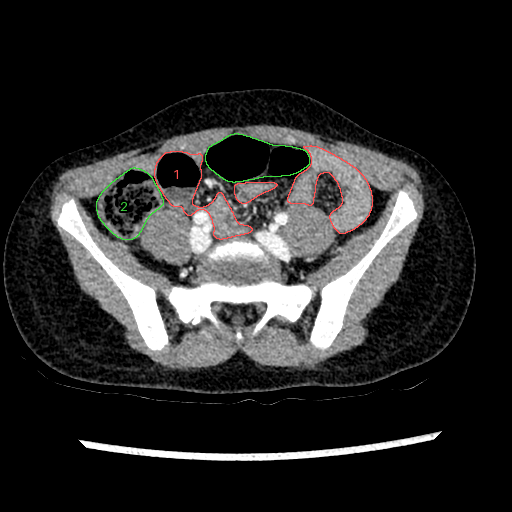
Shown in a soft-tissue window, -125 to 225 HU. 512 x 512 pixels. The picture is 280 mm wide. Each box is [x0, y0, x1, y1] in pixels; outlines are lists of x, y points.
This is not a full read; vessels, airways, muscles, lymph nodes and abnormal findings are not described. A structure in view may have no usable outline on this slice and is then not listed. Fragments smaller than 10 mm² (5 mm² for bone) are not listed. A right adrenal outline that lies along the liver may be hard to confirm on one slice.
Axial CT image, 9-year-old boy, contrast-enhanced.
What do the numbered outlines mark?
1: small intestine
2: large intestine
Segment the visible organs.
Small intestine: outline 170,151 202,155 201,178 192,199 194,205 205,206 213,200 218,192 221,192 236,220 240,224 250,226 252,230 248,233 219,239 213,235 212,220 205,210 199,209 191,215 187,215 180,206 171,205 158,187 154,177 156,162 165,152; outline 245,182 274,182 277,185 274,188 258,195 250,201 246,203 241,203 235,197 234,185 237,183; outline 310,145 322,148 355,167 369,185 372,195 369,215 350,231 339,233 330,221 329,215 341,204 342,197 337,182 328,172 318,176 311,205 287,201 295,177 311,163 310,154 303,147. The large intestine is at outline 133,167 144,170 152,177 161,194 163,204 148,217 136,237 122,239 113,234 100,220 96,210 96,201 101,192 112,181; outline 234,133 250,136 273,145 303,149 309,156 309,164 290,175 227,181 208,167 205,154 209,146. Skeleton: outline 70,200 73,200 86,231 100,251 126,275 154,291 157,309 167,335 167,343 162,348 152,349 146,344 122,291 89,250 58,224 57,220 62,207; outline 264,282 274,282 288,287 306,286 311,291 311,297 294,321 276,314 256,331 254,330 267,309 265,301 214,300 210,303 210,311 216,322 201,316 200,320 194,324 191,320 185,322 180,318 169,298 175,287 189,290 204,284 216,283 237,288 255,286; outline 233,242 250,243 256,249 263,253 262,255 256,256 243,253 237,253 233,256 230,254 223,256 218,255 216,258 210,256 218,246 223,246; outline 401,191 405,192 411,200 416,212 415,218 385,244 366,268 350,295 342,326 331,343 325,348 316,346 310,338 322,302 322,289 346,274 371,250 382,234. Outer skin contour at outline 262,88 297,92 329,106 371,132 418,153 448,182 467,218 475,254 471,297 451,341 425,363 377,383 350,388 305,387 244,394 200,395 96,385 61,375 42,363 18,331 1,286 1,248 14,215 35,179 58,158 110,138 175,102 204,93.